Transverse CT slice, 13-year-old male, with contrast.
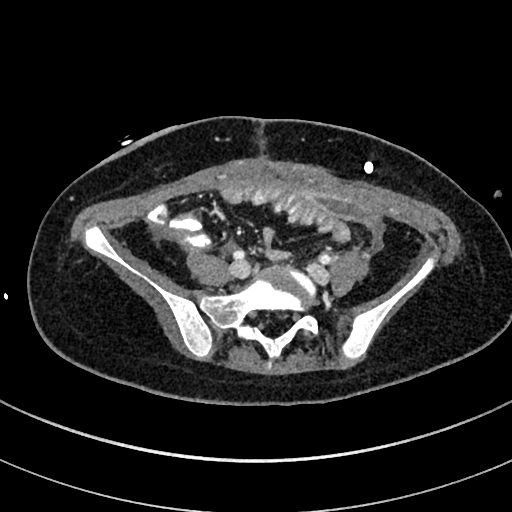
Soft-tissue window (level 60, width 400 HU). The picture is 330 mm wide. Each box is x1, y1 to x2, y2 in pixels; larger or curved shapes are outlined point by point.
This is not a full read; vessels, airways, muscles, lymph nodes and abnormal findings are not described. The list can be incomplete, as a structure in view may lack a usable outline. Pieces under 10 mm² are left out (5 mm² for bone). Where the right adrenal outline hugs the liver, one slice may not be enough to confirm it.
On this slice:
[{"structure": "small bowel", "location": ["outline [160, 204, 164, 204, 166, 206, 166, 215, 170, 220, 185, 212, 189, 212, 194, 215, 203, 229, 212, 239, 209, 247, 200, 248, 190, 245, 182, 240, 171, 229, 151, 221, 147, 216, 148, 213]", "outline [247, 178, 300, 184, 305, 188, 304, 196, 310, 203, 348, 227, 350, 231, 348, 240, 343, 243, 337, 242, 330, 231, 326, 233, 319, 231, 315, 222, 311, 224, 291, 222, 288, 219, 289, 213, 285, 209, 275, 212, 270, 202, 257, 205, 250, 201, 228, 203, 222, 196, 222, 188]", "outline [264, 227, 269, 227, 272, 229, 272, 236, 269, 247, 273, 250, 291, 252, 292, 254, 289, 257, 278, 261, 274, 261, 266, 256, 264, 253, 265, 245, 262, 233, 262, 228]"], "area": "area 20.8 cm²"},
{"structure": "bone", "location": ["outline [94, 227, 99, 229, 115, 253, 131, 268, 166, 292, 193, 303, 207, 327, 211, 338, 210, 347, 206, 354, 197, 355, 188, 347, 170, 305, 153, 285, 118, 261, 96, 251, 86, 243, 86, 231]", "outline [258, 280, 269, 283, 275, 290, 291, 294, 299, 300, 302, 309, 253, 309, 242, 318, 239, 324, 241, 327, 257, 328, 262, 335, 274, 341, 287, 332, 298, 320, 305, 316, 311, 316, 317, 323, 317, 332, 314, 333, 302, 327, 298, 328, 291, 339, 281, 348, 279, 354, 270, 356, 257, 339, 239, 335, 235, 327, 217, 328, 212, 323, 213, 318, 200, 306, 204, 298, 238, 294]", "outline [429, 259, 432, 260, 432, 266, 429, 271, 391, 306, 373, 333, 365, 350, 356, 357, 347, 356, 344, 352, 343, 346, 352, 332, 356, 317, 375, 308, 396, 294, 417, 274]"]},
{"structure": "body surface (skin)", "location": ["outline [217, 116, 293, 118, 344, 126, 397, 144, 435, 166, 480, 203, 510, 240, 510, 327, 481, 350, 424, 375, 338, 401, 299, 405, 213, 405, 173, 399, 100, 377, 61, 357, 36, 328, 26, 285, 30, 254, 46, 212, 74, 180, 111, 153, 123, 152, 169, 125]"]}]